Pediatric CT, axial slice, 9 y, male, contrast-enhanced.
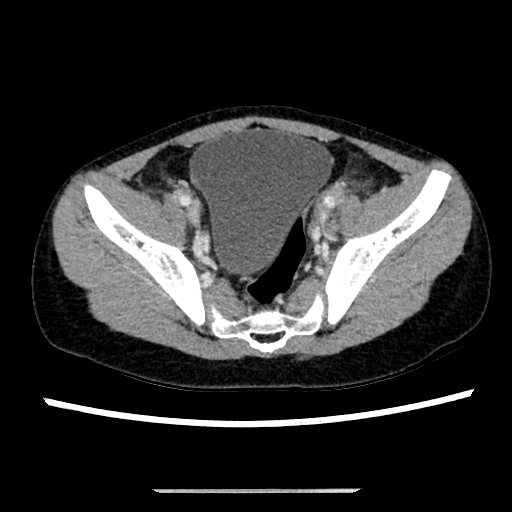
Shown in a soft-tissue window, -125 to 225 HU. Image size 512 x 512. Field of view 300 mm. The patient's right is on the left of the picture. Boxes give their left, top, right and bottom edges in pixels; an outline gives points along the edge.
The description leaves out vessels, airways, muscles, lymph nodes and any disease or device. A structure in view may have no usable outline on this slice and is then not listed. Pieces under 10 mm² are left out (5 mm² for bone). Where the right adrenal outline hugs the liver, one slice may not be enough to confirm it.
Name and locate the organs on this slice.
Urinary bladder: outline (244, 129) (276, 130) (315, 141) (329, 153) (332, 168) (325, 182) (294, 216) (270, 260) (252, 273) (234, 273) (221, 265) (216, 254) (210, 209) (190, 173) (189, 160) (193, 152) (207, 141). Large intestine: outline (306, 207) (308, 211) (305, 219) (305, 232) (308, 240) (308, 250) (294, 283) (285, 295) (272, 305) (256, 306) (251, 304) (246, 299) (244, 292) (246, 283) (271, 262) (290, 226). Bones: outline (87, 185) (98, 190) (137, 230) (152, 239) (176, 247) (183, 254) (198, 278) (204, 309) (202, 323) (196, 323) (131, 254) (112, 241) (96, 225) (85, 197); outline (316, 296) (319, 296) (323, 306) (321, 321) (317, 329) (310, 334) (290, 336) (284, 345) (271, 352) (264, 352) (254, 348) (243, 338) (235, 336) (220, 337) (212, 329) (212, 323) (215, 320) (213, 309) (229, 322) (238, 322) (263, 312) (276, 311) (283, 315) (289, 315) (295, 320) (302, 318) (308, 312) with a hole (282, 329) (286, 331) (285, 335) (273, 343) (260, 344) (249, 336) (253, 331) (268, 333); outline (433, 170) (442, 171) (450, 177) (435, 211) (425, 223) (384, 256) (343, 315) (336, 322) (330, 323) (325, 287) (338, 252) (350, 239) (375, 233) (398, 217) (420, 193). Skin surface at outline (255, 104) (290, 106) (348, 120) (431, 152) (459, 172) (481, 211) (491, 254) (489, 298) (473, 329) (457, 342) (393, 377) (356, 387) (323, 391) (175, 389) (110, 371) (52, 346) (42, 333) (34, 312) (31, 269) (44, 216) (62, 184) (88, 162) (159, 128) (202, 112).